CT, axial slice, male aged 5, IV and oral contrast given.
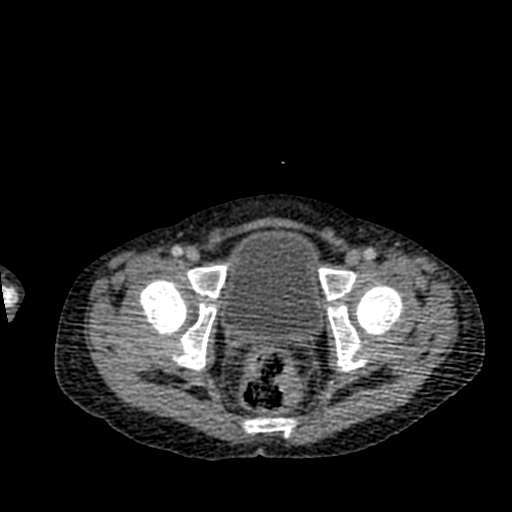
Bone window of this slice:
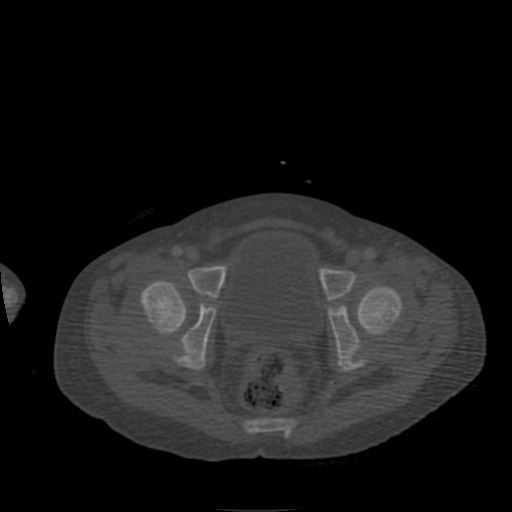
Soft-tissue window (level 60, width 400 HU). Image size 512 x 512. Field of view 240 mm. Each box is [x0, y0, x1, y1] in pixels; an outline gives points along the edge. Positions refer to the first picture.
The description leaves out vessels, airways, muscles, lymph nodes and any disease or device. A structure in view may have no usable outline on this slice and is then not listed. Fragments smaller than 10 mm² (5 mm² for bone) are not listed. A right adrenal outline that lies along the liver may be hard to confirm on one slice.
Outlined structures:
[{"structure": "right femoral head", "location": ["[143, 282, 186, 331]"]},
{"structure": "urinary bladder", "location": ["outline 274,231 299,236 314,253 314,280 322,323 319,330 306,339 249,339 224,327 222,309 236,251 250,236"]},
{"structure": "rectum", "location": ["outline 267,345 291,349 303,364 307,396 303,406 294,413 282,416 254,415 243,411 236,402 234,382 240,364 251,350"]},
{"structure": "left femoral head", "location": ["[358, 286, 401, 333]"]},
{"structure": "other bones", "location": ["outline 201,303 206,307 211,305 215,308 216,323 213,327 214,331 206,343 205,364 199,369 194,369 179,364 173,358 174,356 179,357 184,354 185,352 181,345 181,338 197,322 199,317 199,305", "[187, 265, 226, 298]", "[244, 418, 293, 436]", "[319, 268, 357, 303]", "outline 341,306 345,308 359,340 359,347 352,355 351,360 353,362 361,359 366,360 363,365 347,371 344,371 337,363 338,353 336,350 333,330 330,326 330,320 328,316 328,308 334,309"]},
{"structure": "skin surface", "location": ["outline 258,194 294,194 327,202 406,236 453,268 471,288 484,327 483,360 473,378 441,405 388,439 352,453 318,458 214,460 187,457 138,443 76,405 65,394 56,377 54,349 62,307 81,272 105,253 142,234 210,206"]}]